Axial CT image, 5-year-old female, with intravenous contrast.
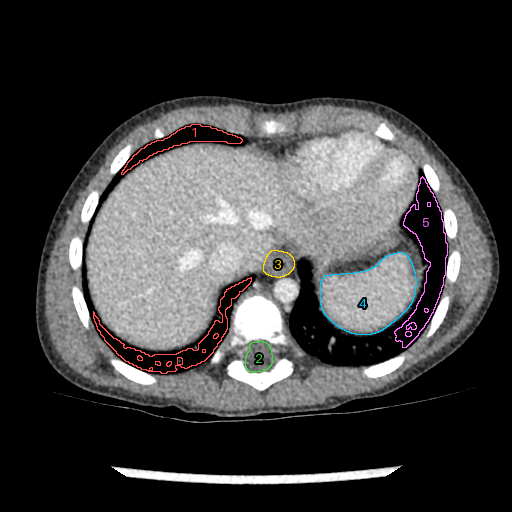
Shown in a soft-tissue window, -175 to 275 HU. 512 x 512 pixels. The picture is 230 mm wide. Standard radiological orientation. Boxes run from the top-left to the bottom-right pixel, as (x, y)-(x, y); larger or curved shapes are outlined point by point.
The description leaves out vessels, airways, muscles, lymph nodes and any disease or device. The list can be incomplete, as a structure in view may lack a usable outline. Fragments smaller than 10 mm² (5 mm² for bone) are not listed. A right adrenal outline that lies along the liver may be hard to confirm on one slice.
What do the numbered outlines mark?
1: right lung
2: spinal canal
3: esophagus
4: spleen
5: left lung
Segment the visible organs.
Liver at outline (193, 145) (243, 149) (279, 164) (288, 189) (317, 213) (321, 231) (329, 240) (362, 245) (391, 237) (398, 242) (385, 251) (336, 261) (316, 259) (293, 244) (283, 242) (266, 252) (259, 269) (249, 271) (240, 247) (231, 240) (221, 241) (208, 256) (209, 267) (217, 280) (213, 309) (205, 328) (189, 341) (168, 349) (150, 349) (132, 343) (107, 325) (92, 297) (87, 269) (92, 231) (104, 204) (128, 175) (159, 156). Right lung at outline (250, 277) (250, 283) (235, 298) (231, 299) (231, 305) (225, 310) (227, 329) (213, 352) (204, 361) (187, 368) (176, 365) (177, 369) (175, 371) (161, 373) (141, 369) (125, 361) (104, 340) (93, 318) (93, 311) (99, 323) (114, 338) (123, 343) (125, 348) (134, 348) (150, 356) (154, 354) (175, 354) (187, 348) (196, 350) (198, 343) (208, 333) (214, 321) (222, 321) (222, 315) (218, 307) (226, 289); outline (191, 124) (200, 124) (202, 126) (216, 128) (228, 134) (240, 137) (242, 141) (240, 143) (227, 143) (225, 141) (190, 141) (180, 145) (174, 145) (168, 149) (158, 151) (142, 161) (140, 160) (137, 164) (121, 174) (127, 162) (141, 148) (156, 140) (162, 140) (177, 130). The spinal canal is at outline (257, 341) (266, 342) (269, 345) (272, 354) (272, 363) (267, 369) (263, 371) (252, 372) (247, 370) (245, 366) (245, 357) (250, 349) (249, 344) (251, 342). The esophagus is at outline (271, 250) (287, 252) (293, 257) (294, 267) (288, 274) (276, 277) (268, 275) (263, 271) (263, 264) (265, 258). Heart at outline (344, 131) (359, 131) (393, 146) (410, 159) (417, 173) (414, 194) (401, 218) (390, 234) (379, 239) (350, 243) (328, 237) (318, 212) (293, 192) (284, 177) (286, 161) (301, 146) (316, 138). Spleen at outline (397, 252) (409, 257) (416, 278) (413, 300) (399, 317) (378, 332) (356, 334) (340, 328) (324, 314) (320, 304) (320, 282) (325, 275) (367, 270) (385, 256). The left lung is at outline (422, 176) (441, 211) (447, 243) (445, 275) (439, 297) (428, 321) (418, 335) (406, 347) (402, 347) (402, 342) (395, 340) (394, 331) (416, 308) (424, 291) (426, 271) (430, 265) (424, 258) (416, 235) (403, 225) (410, 207) (415, 204) (415, 208) (418, 208) (416, 193). The bones are at (69, 237)-(82, 268); (72, 287)-(88, 327); (81, 191)-(98, 222); (110, 145)-(130, 173); outline (112, 360) (118, 360) (144, 372) (151, 376) (155, 381) (150, 384) (141, 384) (135, 382) (119, 372) (113, 365); (156, 130)-(161, 136); (213, 352)-(220, 361); outline (282, 359) (285, 359) (291, 363) (291, 373) (262, 390) (256, 389) (245, 382) (237, 380) (228, 373) (228, 366) (234, 361) (241, 361) (244, 368) (249, 373) (261, 373) (264, 371) (271, 371) (276, 364); (232, 336)-(243, 345); outline (258, 295) (269, 300) (279, 311) (281, 319) (280, 332) (284, 336) (284, 343) (274, 343) (263, 338) (246, 341) (242, 335) (234, 330) (235, 314) (238, 307) (247, 298); (264, 121)-(278, 132); (364, 356)-(403, 378); (375, 123)-(393, 139); (424, 164)-(439, 190); (427, 297)-(448, 336); (444, 210)-(457, 237); (447, 251)-(460, 281). Skin surface: outline (194, 96) (268, 103) (320, 97) (366, 100) (400, 113) (423, 130) (472, 188) (495, 239) (498, 257) (495, 290) (487, 310) (468, 338) (436, 365) (389, 393) (300, 415) (272, 414) (236, 419) (149, 407) (91, 393) (62, 376) (42, 347) (36, 319) (40, 259) (58, 206) (84, 164) (121, 124) (154, 105).